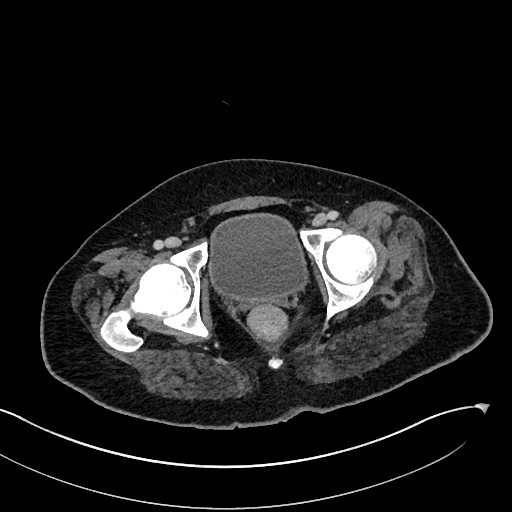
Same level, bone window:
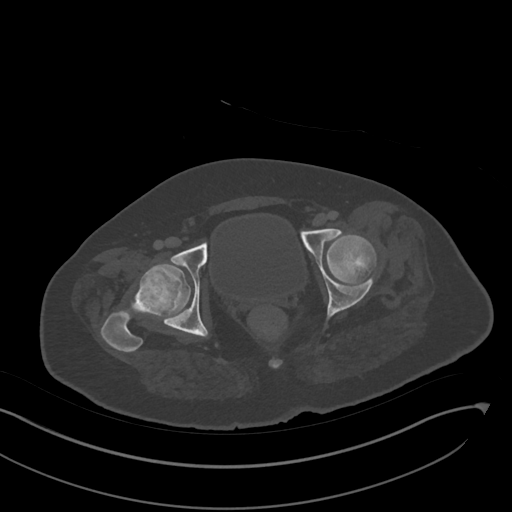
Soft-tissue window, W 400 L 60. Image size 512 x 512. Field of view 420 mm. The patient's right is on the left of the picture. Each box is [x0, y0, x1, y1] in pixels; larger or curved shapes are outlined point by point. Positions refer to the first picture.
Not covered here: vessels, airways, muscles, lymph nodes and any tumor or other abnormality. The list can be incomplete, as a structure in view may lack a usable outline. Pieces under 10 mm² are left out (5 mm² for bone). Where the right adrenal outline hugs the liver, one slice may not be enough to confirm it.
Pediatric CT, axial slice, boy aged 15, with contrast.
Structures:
Head of the right femur: outline 157,264 171,264 182,270 191,289 189,299 180,311 170,316 159,316 148,312 135,313 127,321 126,327 133,335 141,338 142,343 131,352 116,349 102,337 100,329 112,312 126,309 130,305 139,288 140,277
Bladder: outline 247,213 274,214 292,225 308,272 307,281 299,290 270,299 241,300 224,295 215,287 209,277 210,234 220,222
Rectum: [246, 303, 288, 342]
Head of the left femur: [327, 234, 376, 283]
Remaining bones: outline 203,242 207,244 207,260 198,270 199,316 207,330 207,334 205,336 198,336 166,325 163,322 163,319 165,317 173,316 183,309 188,308 191,305 194,296 194,283 191,274 184,266 174,265 170,261 170,258 179,252; [270, 360, 280, 367]; outline 324,228 336,228 342,232 334,241 332,239 324,242 321,261 325,272 334,281 340,284 344,282 356,284 364,282 369,278 372,279 370,288 359,301 329,317 327,316 328,292 326,282 316,258 305,247 300,236 302,230
Body surface (skin): outline 240,158 295,162 344,172 387,186 420,206 447,232 485,290 493,314 487,335 453,361 386,393 324,413 304,411 285,421 259,427 197,429 124,415 102,407 54,377 42,356 40,318 44,295 59,268 91,234 162,182 197,166